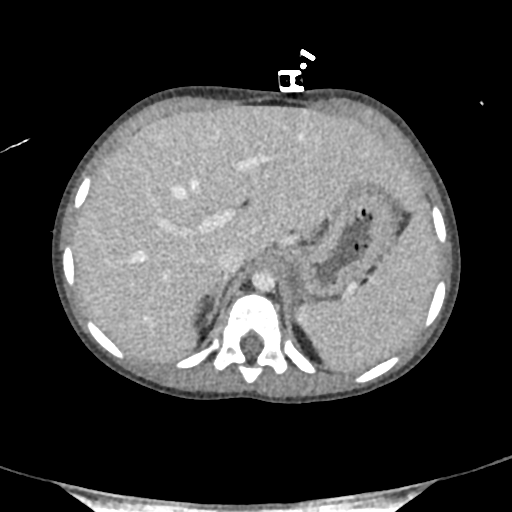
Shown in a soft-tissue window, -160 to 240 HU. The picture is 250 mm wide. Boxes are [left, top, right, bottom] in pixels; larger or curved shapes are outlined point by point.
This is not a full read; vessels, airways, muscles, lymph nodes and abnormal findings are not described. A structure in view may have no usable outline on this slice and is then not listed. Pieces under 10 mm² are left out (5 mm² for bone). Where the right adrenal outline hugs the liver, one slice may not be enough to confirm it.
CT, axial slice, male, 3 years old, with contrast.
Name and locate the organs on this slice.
- Liver: outline 240,105 316,110 345,116 373,127 414,165 428,204 411,212 373,182 351,183 338,207 312,233 292,229 249,260 232,249 221,253 218,258 221,275 201,298 194,313 197,340 188,355 169,362 153,362 131,355 116,345 94,322 82,301 75,277 75,225 91,189 95,170 115,147 150,122 195,110; area 118.4 cm²
- Right adrenal: outline 226,274 228,274 228,276 221,296 218,310 213,319 207,323 206,316 214,304 214,297 212,296 209,298 207,295 213,286; area 1.1 cm²
- Vertebral canal: outline 248,332 255,332 259,334 264,341 263,349 254,357 249,357 246,355 241,350 239,345 240,338
- Left adrenal: [292, 289, 315, 309]
- Left kidney: [294, 302, 307, 327]
- Stomach: outline 357,183 373,184 393,201 398,212 397,234 384,257 368,274 350,282 335,295 316,295 300,283 302,258 323,236 350,187; area 16.4 cm²
- Spleen: outline 423,208 429,208 432,215 443,271 419,334 393,356 360,373 345,374 328,369 304,330 310,303 352,296 380,267 411,219; area 28.1 cm²
- Bone: [64, 249, 73, 281]; [76, 180, 89, 205]; outline 90,324 94,325 118,349 120,355 115,355 110,352 94,337 89,328; outline 215,342 218,345 217,347 211,349 195,365 190,367 181,367 179,365 181,361 194,354 208,349; outline 249,295 260,296 272,305 277,317 279,350 285,361 285,368 281,372 277,372 269,365 263,365 252,381 248,381 244,377 241,368 258,367 258,357 265,346 263,337 253,329 249,329 239,338 239,348 244,358 241,363 232,362 221,369 215,365 232,307 238,299; [284, 342, 313, 372]; [359, 359, 395, 381]; [427, 284, 443, 323]; [433, 209, 445, 239]
- Body surface (skin): outline 180,86 231,86 275,93 297,93 313,88 352,90 388,106 411,129 431,159 449,197 459,239 460,266 457,295 449,320 433,346 408,371 365,393 330,401 274,403 243,398 188,399 151,389 121,375 84,344 64,310 52,269 52,235 62,195 88,149 121,114 148,96